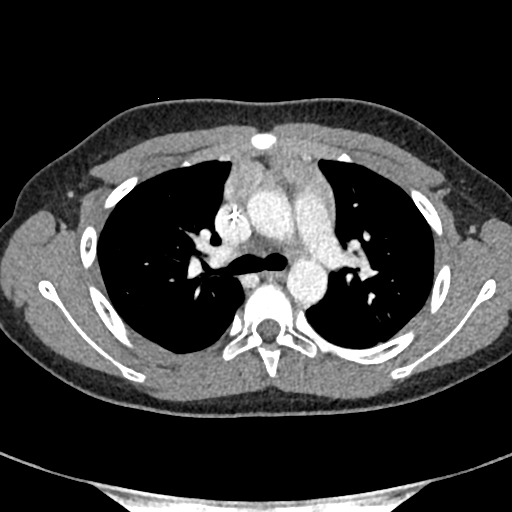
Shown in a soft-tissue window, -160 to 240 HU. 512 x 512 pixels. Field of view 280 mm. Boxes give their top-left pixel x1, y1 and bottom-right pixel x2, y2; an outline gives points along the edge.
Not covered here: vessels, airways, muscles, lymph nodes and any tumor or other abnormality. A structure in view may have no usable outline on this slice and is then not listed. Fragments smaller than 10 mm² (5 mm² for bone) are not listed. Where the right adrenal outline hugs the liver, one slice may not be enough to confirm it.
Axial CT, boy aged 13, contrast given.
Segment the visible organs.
Right lung: outline [205, 162, 225, 162, 229, 170, 221, 186, 221, 200, 213, 216, 213, 226, 197, 231, 195, 222, 189, 230, 180, 225, 177, 227, 191, 241, 185, 279, 197, 279, 199, 282, 191, 299, 196, 302, 204, 279, 220, 278, 223, 275, 217, 271, 234, 261, 238, 273, 230, 276, 239, 283, 243, 297, 229, 324, 212, 343, 192, 351, 173, 351, 135, 329, 116, 308, 102, 274, 98, 243, 118, 203, 137, 186, 166, 172]; x1=212 y1=235 x2=218 y2=243
Thymus: outline [277, 154, 304, 156, 316, 164, 333, 196, 333, 220, 320, 192, 314, 186, 305, 183, 281, 181, 261, 184, 245, 198, 238, 201, 229, 200, 224, 196, 226, 182, 234, 163, 238, 159, 255, 159, 269, 164, 272, 156]
Spinal canal: x1=257 y1=319 x2=279 y2=340
Esophagus: x1=258 y1=271 x2=287 y2=283
Left lung: outline [323, 160, 362, 166, 400, 188, 419, 211, 431, 233, 433, 269, 425, 300, 392, 335, 367, 347, 347, 347, 329, 341, 314, 328, 306, 315, 325, 296, 331, 274, 346, 269, 343, 278, 349, 286, 356, 276, 363, 282, 379, 273, 372, 267, 363, 243, 357, 237, 342, 243, 336, 233, 336, 197, 320, 168] with a hole [364, 229, 372, 236, 368, 242, 361, 239] with a hole [370, 291, 376, 297, 369, 306, 366, 300]
Bones: outline [43, 280, 48, 281, 53, 286, 65, 310, 79, 328, 114, 361, 137, 373, 142, 374, 144, 376, 142, 381, 137, 381, 126, 377, 110, 359, 101, 354, 78, 332, 62, 309, 55, 302, 42, 295, 39, 290, 38, 284]; x1=80 y1=227 x2=96 y2=267; outline [91, 287, 96, 289, 113, 308, 123, 324, 125, 336, 130, 345, 119, 340, 103, 322, 93, 304, 90, 294]; outline [134, 177, 136, 178, 136, 182, 133, 187, 113, 205, 106, 207, 106, 200, 109, 195, 119, 185, 126, 180]; outline [269, 285, 278, 289, 288, 301, 292, 316, 292, 330, 302, 340, 312, 341, 316, 348, 315, 354, 311, 357, 292, 347, 278, 343, 276, 338, 281, 327, 275, 319, 266, 317, 257, 324, 255, 329, 261, 338, 261, 343, 258, 346, 241, 351, 229, 359, 225, 359, 223, 357, 224, 350, 243, 331, 245, 324, 244, 313, 248, 300, 258, 288]; x1=230 y1=316 x2=241 y2=334; x1=251 y1=134 x2=275 y2=149; outline [258, 348, 263, 348, 265, 350, 272, 352, 275, 350, 279, 351, 275, 374, 273, 376, 269, 374]; outline [300, 311, 303, 313, 308, 325, 321, 339, 328, 344, 347, 350, 366, 350, 374, 348, 410, 332, 413, 336, 411, 341, 394, 356, 379, 363, 360, 363, 342, 357, 332, 350, 323, 351, 311, 337, 297, 327, 296, 320]; outline [489, 279, 492, 279, 495, 282, 495, 290, 493, 294, 487, 299, 480, 302, 472, 310, 460, 328, 437, 350, 415, 365, 407, 375, 396, 378, 393, 377, 391, 373, 394, 370, 408, 366, 420, 359, 441, 343, 454, 330, 476, 300, 483, 285]; outline [413, 191, 419, 192, 424, 196, 436, 211, 441, 224, 440, 233, 438, 233, 432, 227, 416, 205, 412, 197]; x1=431 y1=266 x2=450 y2=312
Skin surface: outline [182, 98, 223, 98, 256, 103, 302, 98, 352, 98, 373, 102, 414, 118, 470, 164, 509, 190, 510, 357, 448, 389, 395, 407, 338, 415, 228, 416, 221, 419, 179, 417, 116, 405, 87, 395, 43, 369, 1, 334, 1, 221, 10, 214, 22, 189, 39, 170, 105, 122, 135, 106]